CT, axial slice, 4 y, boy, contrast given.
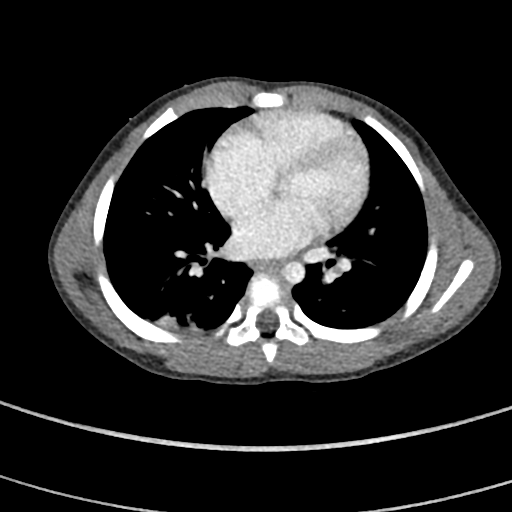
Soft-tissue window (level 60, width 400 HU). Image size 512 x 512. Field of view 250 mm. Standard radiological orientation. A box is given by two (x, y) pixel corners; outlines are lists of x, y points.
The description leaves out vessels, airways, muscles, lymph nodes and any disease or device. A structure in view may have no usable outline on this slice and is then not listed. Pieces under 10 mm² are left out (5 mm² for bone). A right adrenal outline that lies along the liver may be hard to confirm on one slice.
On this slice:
- Spinal canal: outline (264, 311) (270, 311) (277, 315) (279, 325) (274, 331) (262, 331) (256, 326) (257, 316)
- Right lung: outline (211, 108) (246, 108) (249, 111) (232, 121) (211, 145) (207, 140) (204, 142) (199, 164) (198, 188) (206, 193) (229, 232) (222, 243) (209, 239) (204, 241) (199, 251) (175, 249) (171, 255) (179, 261) (159, 282) (159, 292) (173, 278) (183, 274) (200, 280) (215, 261) (242, 264) (250, 275) (231, 312) (216, 325) (200, 325) (194, 318) (197, 300) (188, 311) (176, 313) (166, 309) (156, 317) (141, 315) (114, 286) (104, 252) (106, 221) (114, 191) (124, 171) (149, 138) (191, 112) with a hole (188, 177) (199, 189) (197, 194) (187, 184) with a hole (161, 183) (174, 187) (188, 200) (179, 200) with a hole (192, 198) (203, 208) (199, 212) (191, 208) (189, 200)
- Left lung: outline (358, 121) (376, 132) (409, 171) (423, 205) (425, 255) (415, 284) (402, 301) (393, 303) (396, 307) (393, 312) (367, 325) (337, 327) (320, 323) (307, 315) (293, 290) (308, 278) (310, 266) (319, 267) (319, 282) (325, 288) (362, 262) (383, 269) (370, 259) (344, 252) (342, 245) (334, 242) (360, 218) (374, 191) (374, 162) (366, 142) (355, 127) with a hole (378, 220) (379, 237) (367, 238) (363, 234) (365, 228)
- Heart: outline (272, 109) (310, 110) (347, 124) (365, 149) (368, 181) (356, 213) (338, 231) (297, 253) (264, 258) (245, 252) (236, 241) (230, 222) (212, 198) (206, 167) (215, 144) (231, 126) (247, 116)
- Esophagus: (257, 259)-(282, 268)
- Bones: outline (110, 179) (113, 183) (111, 197) (105, 217) (103, 232) (101, 238) (96, 243) (93, 227) (95, 209) (100, 194) (106, 183); outline (101, 275) (108, 281) (122, 302) (133, 313) (141, 319) (169, 333) (178, 340) (173, 342) (156, 342) (143, 338) (131, 330) (114, 313) (107, 302) (99, 281) (99, 277); (144, 108)-(176, 137); outline (262, 274) (269, 280) (273, 280) (278, 286) (278, 301) (275, 301) (272, 305) (265, 306) (257, 313) (255, 327) (258, 330) (259, 335) (255, 340) (250, 340) (238, 345) (232, 345) (227, 341) (230, 330) (232, 328) (236, 328) (245, 320) (248, 308) (252, 304) (250, 292) (253, 279); (227, 305)-(241, 323); (254, 93)-(282, 107); (262, 343)-(276, 361); outline (278, 306) (284, 307) (288, 312) (289, 319) (305, 332) (308, 340) (305, 343) (299, 345) (288, 339) (280, 339) (276, 336) (276, 332) (280, 326) (279, 316) (275, 309); outline (295, 305) (299, 307) (305, 316) (321, 326) (339, 330) (356, 330) (372, 328) (376, 329) (378, 332) (376, 335) (368, 339) (350, 343) (337, 342) (316, 337) (307, 327) (295, 318); outline (368, 116) (380, 123) (403, 144) (418, 169) (422, 179) (422, 188) (408, 166) (394, 148) (378, 131) (366, 122) (365, 118); outline (432, 246) (435, 248) (436, 251) (436, 265) (431, 283) (419, 305) (409, 315) (405, 316) (408, 300) (420, 278) (428, 253); outline (465, 260) (469, 260) (473, 264) (467, 277) (437, 311) (432, 311) (436, 303) (453, 281) (460, 266)
- Skin surface: outline (225, 76) (331, 84) (367, 96) (407, 121) (432, 149) (497, 246) (500, 275) (495, 291) (483, 309) (455, 335) (412, 359) (358, 379) (333, 383) (220, 385) (171, 379) (132, 363) (87, 331) (63, 302) (50, 274) (48, 248) (58, 218) (101, 150) (132, 117) (177, 88)